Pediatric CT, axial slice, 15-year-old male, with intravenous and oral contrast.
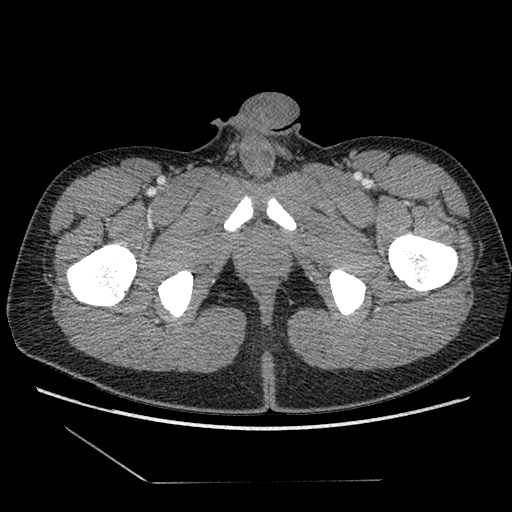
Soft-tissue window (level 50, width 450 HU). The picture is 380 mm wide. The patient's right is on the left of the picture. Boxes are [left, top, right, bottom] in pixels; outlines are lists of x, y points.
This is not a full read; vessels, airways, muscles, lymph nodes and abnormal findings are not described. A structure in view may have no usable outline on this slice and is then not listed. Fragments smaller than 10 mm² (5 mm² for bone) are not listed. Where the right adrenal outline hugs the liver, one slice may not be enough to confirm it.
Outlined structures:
- Right proximal femur: outline 110,244 122,246 131,253 136,266 135,273 124,291 124,296 119,301 108,306 93,305 83,301 75,294 68,282 67,273 73,265 86,256
- Prostate: [244, 222, 275, 244]
- Left proximal femur: outline 405,235 425,238 450,247 455,251 457,262 448,281 432,289 419,290 408,285 395,273 388,259 389,248 395,239
- Other bones: [158, 270, 193, 317]; outline 246,197 251,202 252,214 250,218 232,231 226,229 224,226 225,221 240,202; outline 272,198 275,199 295,222 295,226 292,229 287,229 283,227 268,215 268,202; [329, 269, 365, 315]
- Skin surface: outline 265,92 289,97 297,106 301,131 318,144 329,146 368,136 408,138 436,146 462,165 486,199 510,253 510,292 499,332 492,344 419,389 373,405 317,415 264,413 216,417 169,411 112,395 28,357 16,343 10,326 8,291 34,210 56,176 85,156 114,148 151,146 178,151 198,148 214,135 221,121 233,115 252,96